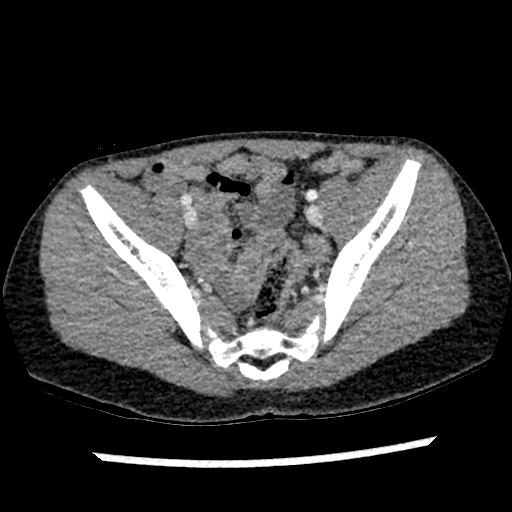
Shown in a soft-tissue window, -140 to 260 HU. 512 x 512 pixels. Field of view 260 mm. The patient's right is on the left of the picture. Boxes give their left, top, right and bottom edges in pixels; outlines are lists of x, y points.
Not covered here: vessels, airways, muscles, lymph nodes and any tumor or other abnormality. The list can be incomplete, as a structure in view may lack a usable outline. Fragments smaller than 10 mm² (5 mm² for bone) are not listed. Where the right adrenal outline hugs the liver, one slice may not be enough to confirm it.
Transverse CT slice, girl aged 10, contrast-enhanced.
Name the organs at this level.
Small intestine, large intestine and rectum.
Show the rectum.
Outline (288, 243) (293, 244) (302, 253) (304, 258) (303, 272) (291, 284) (283, 308) (279, 314) (267, 322) (255, 321) (251, 313) (252, 305) (266, 269) (275, 254).
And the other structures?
- Small intestine: outline (238, 152) (269, 158) (293, 169) (295, 213) (285, 226) (285, 241) (268, 260) (251, 302) (242, 312) (234, 314) (220, 300) (214, 286) (193, 270) (186, 256) (186, 238) (200, 224) (193, 196) (189, 192) (180, 195) (150, 192) (139, 181) (147, 167) (159, 158) (167, 158) (178, 165) (202, 166) with a hole (232, 172) (243, 172) (249, 179) (261, 175) (264, 179) (254, 187) (259, 200) (256, 205) (249, 201) (235, 205) (244, 224) (254, 235) (231, 263) (229, 257) (243, 234) (229, 222) (223, 205) (234, 196) (246, 197) (251, 190) (248, 183) (231, 178) (228, 175)
- Large intestine: outline (307, 232) (320, 233) (325, 235) (331, 247) (331, 255) (327, 261) (324, 263) (316, 264) (305, 274) (307, 267) (306, 256) (303, 250) (296, 243) (288, 238) (291, 238) (299, 242) (303, 234); left=306, top=150, right=364, bottom=173
- Bones: outline (88, 185) (138, 237) (166, 254) (174, 263) (186, 283) (190, 297) (197, 304) (201, 347) (190, 340) (145, 280) (106, 241) (92, 219) (81, 192); outline (316, 316) (319, 317) (319, 327) (315, 332) (318, 341) (313, 353) (305, 361) (284, 351) (278, 351) (263, 359) (248, 353) (242, 353) (226, 367) (223, 367) (215, 362) (208, 348) (214, 339) (209, 335) (208, 328) (224, 343) (233, 342) (241, 336) (263, 329) (277, 331) (288, 338) (299, 338) (306, 332); outline (287, 359) (287, 369) (277, 377) (270, 378) (267, 380) (252, 379) (244, 375) (239, 368) (239, 363) (243, 363) (253, 366) (263, 372) (277, 362); outline (406, 160) (418, 162) (420, 166) (404, 217) (372, 262) (360, 291) (337, 330) (324, 341) (324, 298) (331, 269) (342, 248) (375, 215)
- Skin surface: outline (252, 130) (400, 136) (423, 142) (442, 155) (479, 200) (510, 259) (510, 300) (486, 360) (440, 387) (356, 414) (337, 417) (259, 416) (221, 425) (175, 425) (153, 421) (58, 389) (36, 378) (16, 343) (1, 299) (1, 280) (22, 230) (55, 184) (73, 167) (99, 156) (188, 136)